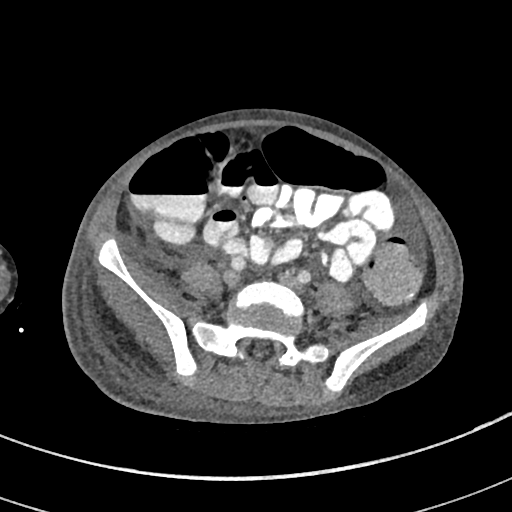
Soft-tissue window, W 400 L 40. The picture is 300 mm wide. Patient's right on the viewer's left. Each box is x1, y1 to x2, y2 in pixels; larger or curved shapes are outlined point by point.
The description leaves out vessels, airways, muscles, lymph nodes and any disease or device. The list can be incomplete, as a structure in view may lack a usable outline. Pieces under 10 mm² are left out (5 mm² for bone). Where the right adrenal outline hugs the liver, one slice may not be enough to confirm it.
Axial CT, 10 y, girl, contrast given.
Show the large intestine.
Outline [204, 130, 243, 134, 252, 139, 252, 145, 249, 150, 235, 155, 230, 149, 215, 170, 212, 194, 194, 236, 185, 243, 167, 243, 156, 234, 144, 215, 129, 208, 126, 187, 134, 171, 158, 149, 178, 138]; outline [287, 125, 297, 126, 348, 150, 376, 159, 385, 172, 384, 184, 364, 191, 346, 192, 293, 185, 281, 180, 271, 169, 260, 148, 265, 136]; outline [390, 233, 399, 234, 406, 239, 424, 271, 423, 282, 417, 297, 411, 303, 401, 306, 381, 304, 369, 294, 362, 283, 362, 271, 366, 261, 380, 238]; 57.9 cm².
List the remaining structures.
Small intestine: outline [253, 148, 259, 149, 274, 176, 285, 184, 342, 193, 380, 189, 389, 197, 395, 225, 376, 240, 351, 280, 344, 282, 331, 278, 320, 259, 320, 250, 331, 250, 334, 244, 321, 241, 317, 233, 341, 222, 344, 218, 338, 213, 316, 229, 255, 229, 254, 234, 273, 239, 301, 237, 301, 254, 277, 267, 250, 263, 241, 254, 224, 253, 203, 241, 199, 225, 212, 201, 217, 171, 229, 153, 236, 156]; 48.3 cm²
Bones: outline [112, 239, 115, 242, 127, 272, 137, 286, 150, 299, 178, 317, 183, 323, 187, 348, 195, 364, 195, 369, 191, 374, 184, 375, 177, 371, 174, 349, 168, 331, 162, 320, 149, 304, 128, 283, 100, 262, 99, 255, 102, 246, 108, 240]; outline [199, 322, 219, 326, 224, 329, 233, 324, 245, 328, 251, 327, 272, 331, 285, 337, 292, 337, 293, 346, 300, 353, 305, 353, 309, 348, 316, 346, 325, 348, 327, 355, 321, 360, 311, 361, 301, 358, 295, 364, 287, 365, 280, 362, 280, 358, 288, 349, 283, 342, 271, 337, 244, 336, 235, 342, 238, 348, 243, 349, 244, 356, 242, 359, 233, 359, 231, 356, 218, 354, 199, 344, 193, 331, 194, 326]; outline [263, 282, 277, 284, 293, 292, 301, 303, 301, 313, 298, 315, 289, 315, 285, 313, 280, 307, 267, 301, 251, 303, 247, 306, 238, 306, 236, 304, 238, 301, 238, 294, 246, 287]; outline [423, 303, 426, 307, 426, 314, 424, 322, 420, 326, 407, 331, 375, 349, 357, 366, 339, 390, 333, 390, 328, 387, 326, 381, 331, 376, 336, 360, 342, 352, 400, 324]
Skin surface: x1=1 y1=247 x2=17 y2=310; outline [243, 108, 271, 108, 306, 114, 349, 130, 408, 174, 445, 219, 461, 258, 461, 304, 447, 350, 439, 362, 415, 382, 368, 405, 323, 417, 270, 425, 225, 425, 180, 421, 126, 407, 106, 395, 77, 363, 64, 332, 62, 288, 78, 228, 94, 196, 117, 170, 159, 140, 207, 116]